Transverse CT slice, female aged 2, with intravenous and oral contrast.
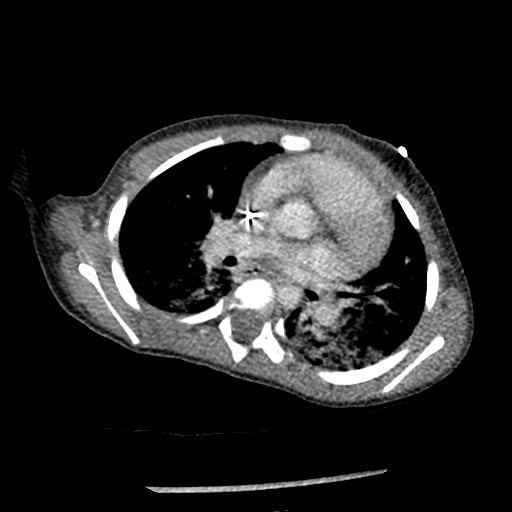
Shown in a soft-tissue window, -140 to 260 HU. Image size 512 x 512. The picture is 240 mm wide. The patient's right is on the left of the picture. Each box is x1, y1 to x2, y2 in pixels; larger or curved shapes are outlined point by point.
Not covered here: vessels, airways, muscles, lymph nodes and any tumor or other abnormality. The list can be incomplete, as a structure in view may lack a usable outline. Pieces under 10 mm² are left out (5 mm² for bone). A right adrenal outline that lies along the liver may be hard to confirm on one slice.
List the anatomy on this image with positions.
Right lung: outline [233, 140, 273, 141, 282, 151, 250, 183, 233, 215, 217, 221, 205, 240, 204, 254, 210, 262, 227, 256, 235, 258, 231, 289, 213, 305, 197, 313, 177, 315, 158, 310, 138, 297, 119, 257, 118, 233, 128, 204, 142, 186, 173, 165, 197, 152]; 36.0 cm²
Spinal canal: x1=231 y1=309 x2=263 y2=341
Esophagus: x1=233 y1=258 x2=276 y2=283; 1.7 cm²
Heart: outline [288, 152, 321, 153, 351, 160, 362, 167, 382, 190, 391, 217, 389, 239, 382, 255, 364, 273, 336, 281, 301, 280, 283, 273, 248, 243, 239, 216, 244, 186, 259, 164]; 34.8 cm²
Left lung: outline [394, 203, 400, 206, 419, 233, 427, 254, 424, 309, 413, 332, 395, 351, 357, 367, 342, 356, 334, 336, 347, 305, 341, 292, 347, 290, 350, 282, 366, 272, 384, 253, 392, 232]; 19.1 cm²
Bones: outline [81, 263, 87, 264, 95, 270, 100, 287, 106, 299, 125, 324, 133, 332, 138, 340, 137, 343, 134, 343, 132, 341, 127, 332, 109, 309, 96, 287, 80, 273, 78, 267]; outline [124, 195, 126, 198, 126, 207, 124, 214, 118, 229, 115, 232, 114, 236, 110, 239, 107, 234, 110, 213, 115, 204]; outline [115, 260, 121, 268, 133, 290, 135, 295, 134, 298, 138, 305, 136, 308, 126, 302, 116, 286, 112, 274, 112, 264]; outline [218, 137, 221, 138, 223, 142, 222, 143, 211, 145, 196, 151, 174, 163, 156, 175, 151, 175, 151, 173, 156, 168, 176, 154, 198, 144, 214, 140]; x1=184 y1=300 x2=223 y2=323; x1=219 y1=318 x2=246 y2=361; x1=229 y1=279 x2=272 y2=310; outline [266, 323, 269, 323, 272, 335, 284, 352, 281, 360, 277, 363, 273, 361, 261, 347, 255, 347, 253, 345, 253, 341, 261, 333, 262, 328]; x1=275 y1=319 x2=283 y2=334; x1=282 y1=135 x2=309 y2=150; outline [403, 350, 406, 351, 398, 362, 387, 371, 369, 380, 353, 384, 335, 384, 326, 381, 321, 375, 326, 373, 359, 370, 370, 365, 372, 366]; outline [438, 336, 440, 336, 444, 341, 442, 346, 414, 366, 390, 390, 385, 392, 383, 389, 411, 364]; x1=397 y1=194 x2=418 y2=227; x1=426 y1=264 x2=438 y2=307
Skin surface: outline [216, 114, 254, 114, 337, 123, 389, 142, 398, 147, 403, 157, 410, 157, 436, 197, 471, 295, 471, 341, 459, 364, 447, 376, 420, 393, 392, 403, 367, 407, 325, 407, 207, 367, 132, 351, 89, 329, 61, 306, 44, 277, 28, 226, 14, 197, 16, 175, 21, 170, 26, 171, 36, 187, 48, 195, 82, 194, 94, 189, 121, 154, 140, 138, 176, 122]